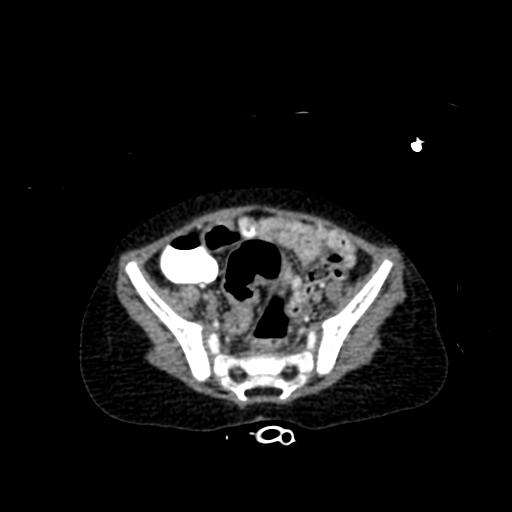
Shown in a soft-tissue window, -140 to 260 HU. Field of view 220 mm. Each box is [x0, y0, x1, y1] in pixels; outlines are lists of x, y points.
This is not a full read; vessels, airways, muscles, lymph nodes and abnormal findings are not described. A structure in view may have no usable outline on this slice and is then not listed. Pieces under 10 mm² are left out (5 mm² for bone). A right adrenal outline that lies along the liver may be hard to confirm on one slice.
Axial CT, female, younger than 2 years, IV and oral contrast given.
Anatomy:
- Large bowel: outline 214,220 229,222 246,238 264,238 281,249 290,269 284,300 290,331 281,347 269,350 252,346 247,341 249,330 236,335 223,331 222,314 229,305 220,282 228,248 213,255 218,272 210,283 172,283 162,273 159,258 165,244 177,234; area 18.5 cm²
- Small bowel: outline 240,214 248,214 256,219 285,215 340,230 354,244 357,264 346,279 330,279 317,289 312,296 312,317 306,322 296,322 290,317 286,305 290,296 291,277 300,268 296,256 268,237 245,235 236,223; area 10.6 cm²
- Bone: outline 130,262 135,262 148,285 178,316 188,322 201,326 201,340 210,372 204,379 199,380 194,376 177,338 136,289 126,271 126,266; [208, 334, 218, 353]; outline 304,352 311,354 313,365 309,371 303,373 305,380 283,399 280,397 283,390 270,383 263,385 256,384 246,388 243,391 246,398 241,400 230,388 223,385 221,381 222,377 214,371 214,360 218,355 235,360 247,360 261,356 281,359 with a hole 286,362 296,363 299,366 297,373 287,382 274,377 with a hole 235,363 243,367 253,377 242,384 230,386 231,382 226,374 227,368; outline 385,260 388,260 391,266 375,297 348,331 330,370 326,373 320,373 317,370 317,362 324,331 322,324 337,315 354,298
- Body surface (skin): outline 256,186 296,188 325,197 371,223 406,254 431,294 447,351 445,380 431,399 404,411 326,428 256,424 209,431 129,423 109,415 95,403 80,370 80,329 92,291 116,246 145,220 182,200 214,190